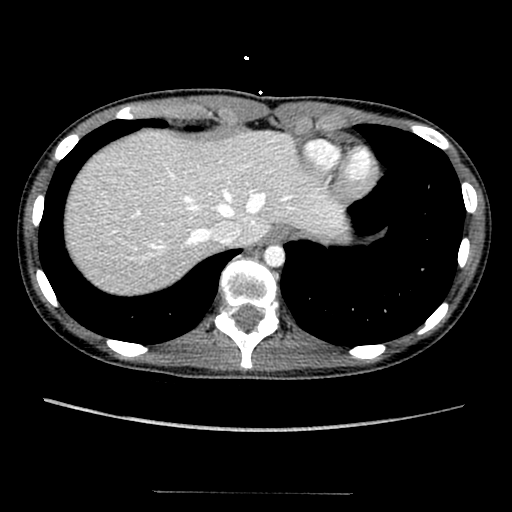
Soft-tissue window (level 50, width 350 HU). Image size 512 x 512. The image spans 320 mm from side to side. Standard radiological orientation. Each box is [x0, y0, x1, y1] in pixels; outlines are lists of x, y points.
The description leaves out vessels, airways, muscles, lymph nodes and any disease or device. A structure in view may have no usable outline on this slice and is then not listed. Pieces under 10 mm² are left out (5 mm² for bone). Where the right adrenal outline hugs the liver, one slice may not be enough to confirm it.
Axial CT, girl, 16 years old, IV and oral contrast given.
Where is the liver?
Outline 144,129 189,140 226,138 250,131 288,134 309,178 325,196 346,208 345,217 335,228 320,234 289,224 272,223 255,243 217,249 162,288 131,295 106,291 90,281 70,255 64,231 66,204 74,181 93,155 109,144; 120.6 cm².
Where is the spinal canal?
At [234, 304, 260, 327].
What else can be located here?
Right lung: outline 115,120 160,121 162,124 142,125 109,140 91,153 75,172 61,212 61,247 79,275 106,296 141,298 175,286 213,256 236,251 221,268 215,294 201,318 190,329 154,343 115,339 83,325 60,302 40,258 40,223 46,195 58,165 85,136; 45.3 cm²
Left lung: outline 361,124 396,128 438,148 455,173 464,212 453,278 439,304 418,325 396,337 378,343 340,345 300,325 282,294 281,282 286,264 285,245 289,242 310,242 328,252 354,250 369,248 388,234 388,223 365,233 352,212 389,170 357,129; 92.7 cm²
Heart: outline 320,132 348,134 360,140 370,151 377,165 378,174 373,185 361,196 352,200 334,198 312,178 302,157 301,143 305,136; 15.6 cm²
Esophagus: [268, 227, 290, 241]; 1.1 cm²
Bones: [32, 196, 43, 225]; outline 38,270 41,271 47,279 55,296 56,305 52,304 43,294 36,277 36,273; outline 70,135 76,135 78,138 77,142 63,157 58,159 55,156 56,149 59,144; [107, 340, 146, 356]; [117, 107, 132, 118]; outline 238,260 249,260 263,266 272,275 276,287 270,304 272,305 275,302 277,304 274,308 278,320 277,327 254,346 250,355 250,367 244,367 241,364 241,350 215,323 216,317 222,312 228,313 236,308 228,317 233,320 234,325 240,331 249,334 258,330 257,326 265,316 263,307 249,301 233,306 226,299 226,292 222,285 223,272 231,263 with a hole 237,273 243,273 248,279 254,277 262,281 265,285 265,295 262,298 252,300 243,296 233,298 228,290 227,281; [350, 345, 384, 358]; outline 413,126 423,126 431,128 436,131 445,138 448,143 447,147 439,147 423,138 413,130; outline 444,303 447,305 447,310 444,316 434,326 423,333 419,333 419,331 425,326 427,319; [458, 238, 469, 266]; [462, 183, 477, 212]
Skin surface: outline 180,88 224,88 270,96 332,96 378,102 416,114 450,136 477,170 487,192 491,212 491,241 483,275 473,297 452,327 431,346 393,367 364,375 317,380 231,381 144,373 94,359 60,337 39,315 22,281 16,229 24,186 47,148 81,117 122,98